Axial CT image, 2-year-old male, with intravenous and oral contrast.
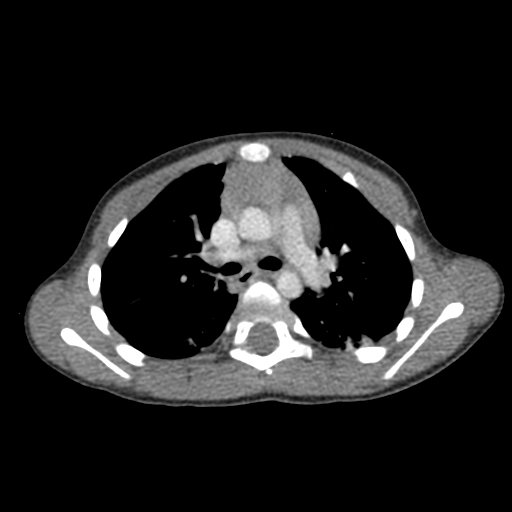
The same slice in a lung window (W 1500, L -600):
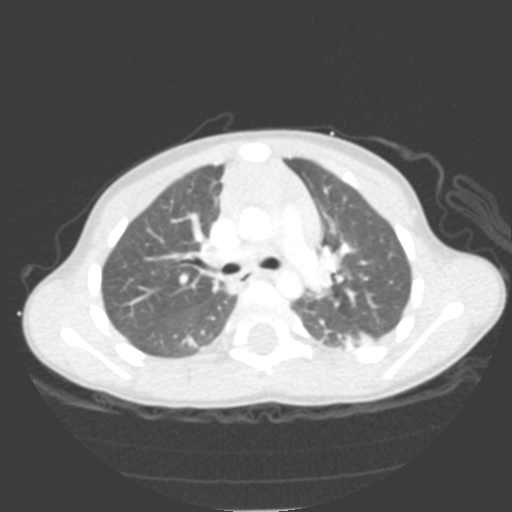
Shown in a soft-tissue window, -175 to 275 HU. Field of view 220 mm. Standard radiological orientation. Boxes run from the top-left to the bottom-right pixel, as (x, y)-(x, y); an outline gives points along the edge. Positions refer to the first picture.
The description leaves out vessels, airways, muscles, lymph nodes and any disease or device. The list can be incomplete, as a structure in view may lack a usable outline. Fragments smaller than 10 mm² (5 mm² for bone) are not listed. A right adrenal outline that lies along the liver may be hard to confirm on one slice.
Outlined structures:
| Structure | Location |
|---|---|
| Spinal canal | outline (263, 325) (273, 329) (276, 336) (276, 342) (275, 346) (270, 351) (260, 353) (255, 351) (250, 346) (248, 342) (248, 337) (253, 328) |
| Right lung | outline (207, 164) (224, 165) (220, 210) (208, 236) (205, 237) (198, 224) (194, 223) (194, 236) (200, 244) (194, 255) (214, 270) (207, 272) (212, 278) (213, 289) (223, 288) (235, 295) (235, 305) (220, 333) (192, 355) (178, 358) (149, 355) (131, 344) (111, 323) (102, 300) (102, 266) (139, 213) (172, 182) |
| Left lung | outline (287, 158) (312, 160) (354, 188) (390, 224) (405, 253) (411, 268) (409, 298) (397, 324) (377, 339) (361, 333) (357, 338) (347, 335) (339, 344) (327, 345) (308, 331) (292, 308) (292, 303) (302, 296) (319, 299) (329, 293) (334, 283) (343, 280) (338, 273) (340, 261) (351, 248) (344, 241) (333, 252) (321, 244) (320, 215) (302, 180) (285, 163) |
| Thymus | outline (264, 161) (280, 163) (301, 183) (305, 191) (307, 206) (305, 221) (300, 208) (292, 201) (288, 201) (276, 211) (247, 204) (235, 218) (229, 217) (223, 212) (222, 197) (231, 168) (241, 162) |
| Esophagus | (236, 268)-(274, 287) |
| Bones | outline (66, 327) (73, 330) (89, 346) (99, 352) (129, 376) (127, 378) (121, 376) (107, 366) (90, 351) (82, 347) (70, 345) (67, 343) (61, 336) (61, 331); (88, 264)-(100, 295); (90, 306)-(109, 334); (108, 219)-(126, 245); (116, 344)-(143, 365); outline (279, 320) (286, 324) (287, 330) (293, 340) (310, 348) (310, 356) (303, 354) (282, 359) (270, 367) (272, 371) (269, 374) (264, 369) (258, 369) (241, 360) (236, 359) (231, 355) (230, 352) (237, 348) (245, 350) (250, 354) (256, 354) (259, 356) (266, 356) (273, 352) (279, 345) (279, 338) (272, 324); (235, 321)-(253, 343); (240, 143)-(268, 160); outline (256, 282) (263, 282) (269, 286) (278, 294) (280, 301) (277, 304) (271, 304) (267, 301) (255, 299) (245, 301) (244, 294); (293, 318)-(307, 336); (345, 174)-(354, 183); (355, 347)-(385, 363); outline (455, 302) (459, 302) (463, 306) (461, 313) (458, 316) (449, 318) (437, 325) (421, 344) (400, 365) (396, 371) (390, 377) (386, 378) (384, 376) (385, 374) (437, 320) (444, 308) (448, 304); (396, 225)-(414, 259); (397, 317)-(413, 341); (412, 279)-(423, 306) |
| Skin surface | outline (261, 131) (302, 132) (334, 138) (369, 152) (394, 169) (411, 189) (432, 232) (447, 246) (488, 264) (499, 277) (503, 302) (496, 318) (480, 338) (444, 369) (401, 391) (373, 399) (319, 404) (258, 402) (217, 407) (149, 404) (84, 385) (48, 365) (28, 339) (26, 309) (36, 289) (73, 251) (104, 194) (126, 174) (167, 151) (207, 138) |